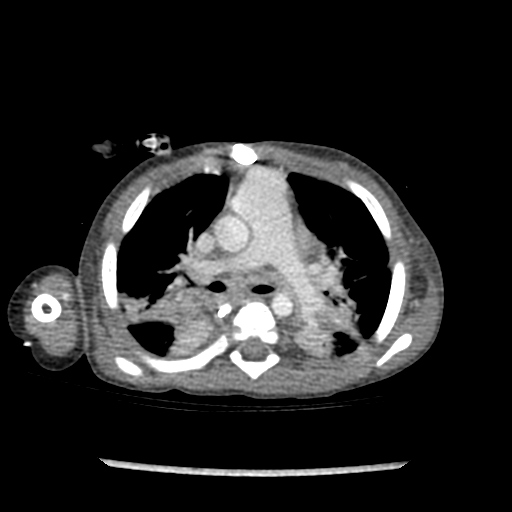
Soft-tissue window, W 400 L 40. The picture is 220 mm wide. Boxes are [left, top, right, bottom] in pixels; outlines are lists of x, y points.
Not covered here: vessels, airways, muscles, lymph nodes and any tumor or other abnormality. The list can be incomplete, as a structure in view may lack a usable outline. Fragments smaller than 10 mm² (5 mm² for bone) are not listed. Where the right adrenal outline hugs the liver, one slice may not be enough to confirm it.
Axial CT image, 2-year-old male, IV and oral contrast given.
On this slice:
[{"structure": "spinal canal", "location": ["[241, 338, 265, 360]"]},
{"structure": "right lung", "location": ["outline 200,174 217,176 226,182 220,209 195,236 191,225 187,229 185,247 175,254 174,263 155,271 165,276 172,275 162,291 133,295 120,290 118,256 124,239 159,194", "[131, 324, 171, 353]"], "area": "about 14.4 cm² on this slice"},
{"structure": "left lung", "location": ["outline 292,174 336,186 353,195 366,208 381,235 387,250 385,267 389,272 389,292 381,318 367,336 362,332 358,303 346,286 347,266 344,261 349,256 341,243 329,246 309,227 290,183", "[339, 335, 352, 350]"], "area": "about 13.2 cm² on this slice"},
{"structure": "esophagus", "location": ["[216, 301, 233, 319]"]},
{"structure": "skeleton", "location": ["[31, 293, 61, 322]", "[102, 244, 116, 307]", "[116, 358, 140, 375]", "[123, 189, 148, 231]", "outline 222,336 225,337 227,342 224,349 214,355 207,362 198,368 167,372 157,369 147,361 147,359 164,361 189,359 209,348", "outline 234,351 237,351 241,359 245,362 263,362 270,354 276,355 278,357 278,360 255,378 253,378 232,360 230,355", "[231, 145, 257, 165]", "[234, 302, 277, 343]", "outline 351,182 361,186 368,191 381,206 389,225 390,233 388,237 382,232 363,200 352,190 350,186", "outline 398,263 400,263 403,266 404,271 404,292 402,301 393,325 388,333 381,340 379,340 377,331 386,310 390,295 394,268", "outline 404,334 409,334 411,336 411,341 409,344 405,348 394,353 380,365 378,365 377,362 387,352 396,340"]},
{"structure": "outer skin contour", "location": ["outline 260,140 317,144 350,154 372,168 401,199 429,241 443,280 443,311 439,328 432,343 416,361 382,381 326,397 264,400 245,395 208,399 174,388 159,395 138,393 115,387 97,377 83,356 65,369 50,369 32,356 10,321 8,309 14,292 29,274 40,268 61,266 72,272 78,270 80,253 98,209 131,168 160,154 200,142 250,143"]}]